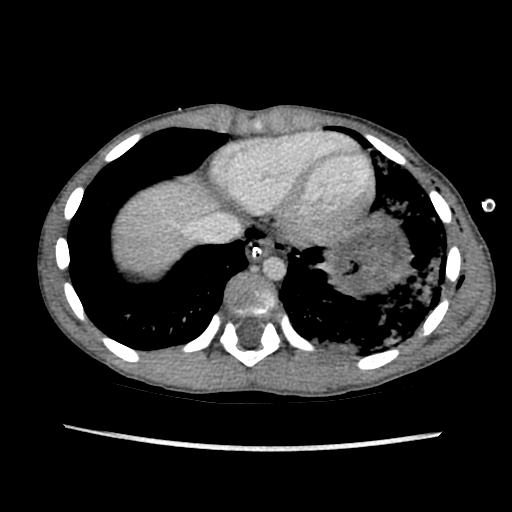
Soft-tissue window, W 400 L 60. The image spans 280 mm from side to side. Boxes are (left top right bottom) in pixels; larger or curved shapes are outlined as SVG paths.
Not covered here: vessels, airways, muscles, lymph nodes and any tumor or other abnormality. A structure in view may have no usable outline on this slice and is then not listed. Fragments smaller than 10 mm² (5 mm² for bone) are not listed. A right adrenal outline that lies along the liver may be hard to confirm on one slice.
Axial CT image, male, 7 years old, contrast-enhanced.
Outlined structures:
Vertebral canal: (240 320 262 343). Right lung at outline M173 127L211 130L226 134L228 138L195 169L142 187L120 206L109 227V252L115 270L127 282L154 285L162 281L190 250L235 240L247 242L244 248L247 266L226 282L219 308L195 338L159 349H134L105 334L86 314L70 278L68 227L84 191L104 166L144 137Z. Left lung: outline M337 125L359 131L385 157L407 168L426 189L448 234L446 281L438 304L408 340L365 356L356 355L345 347L315 345L302 337L280 306L276 291V285L285 272L284 253L292 246H321L325 257L323 269L336 286L348 292L380 290L396 282L406 271L408 252L395 224L370 209L375 189L370 160L352 138L331 129Z. Heart: outline M310 130L336 131L354 139L371 165L374 194L362 214L340 233L318 242L297 243L278 237L225 199L212 183L210 163L215 152L230 142Z. Esophagus: (246 239 268 261). Liver: outline M180 175L198 178L215 197L218 205L215 227L157 279L145 280L127 273L117 266L112 252V231L119 210L141 190Z. The stomach is at outline M377 227L393 228L403 243L405 256L397 274L385 283L366 289L350 288L337 282L331 263L334 248L360 232Z. The bone is at (55 238 69 268); outline M77 188H80L82 190L81 200L72 216L67 218L64 213L65 205L72 192Z; outline M67 283L73 289L82 306V319L76 315L67 300L64 290V286Z; outline M105 339L113 340L131 349L138 357L137 360L127 361L119 357L106 346L104 343Z; outline M136 134L139 135L137 140L128 149L113 159H106V156L114 147Z; outline M214 316L218 317L219 324L209 343L205 347L200 349L186 351L185 347L190 342L199 337L206 330Z; outline M228 324H231L234 327L235 334L237 337L235 346L240 351L261 350L263 348L261 338L265 327L268 324H271L273 326L279 338V342L277 345L278 346L272 352L267 354L253 365H246L230 353L220 341V338Z; outline M285 316L291 328L310 345L309 349H302L297 347L293 345L287 338L281 323L282 319Z; outline M391 350H395L397 352L396 356L379 367L371 369H362L358 365L362 359L368 356Z; outline M368 135L378 139L395 150L403 157L404 162L399 163L386 156L368 139Z; outline M444 301L448 303V306L443 317L434 329L428 334H425V321L429 315Z; outline M433 191L439 194L448 205L450 211L449 221H444L436 211L430 197V194Z; (446 247 460 280). The body surface (skin) is at outline M204 104H228L249 109L277 105L310 106L368 120L408 141L449 180L477 216L495 274L493 307L482 328L459 350L423 369L377 387L330 397L169 391L124 377L76 346L51 317L38 282V244L50 206L69 179L124 130L167 112Z.